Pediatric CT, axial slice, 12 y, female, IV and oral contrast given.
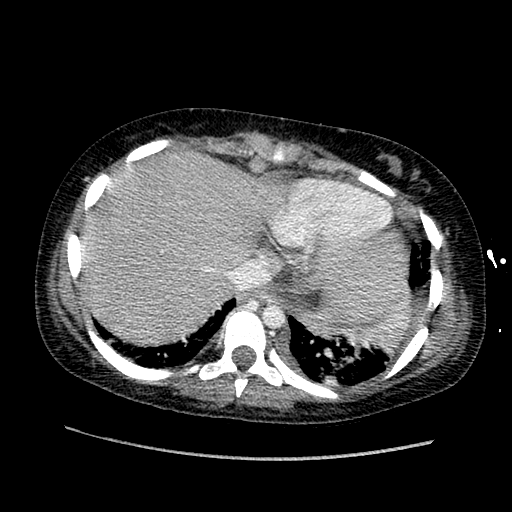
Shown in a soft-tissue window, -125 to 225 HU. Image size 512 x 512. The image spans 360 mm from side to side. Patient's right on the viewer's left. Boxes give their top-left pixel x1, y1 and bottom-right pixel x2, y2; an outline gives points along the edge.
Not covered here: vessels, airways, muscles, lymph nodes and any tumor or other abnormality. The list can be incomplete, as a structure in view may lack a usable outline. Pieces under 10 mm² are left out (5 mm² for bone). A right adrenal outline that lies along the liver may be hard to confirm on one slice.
Anatomy:
- Liver: outline [175, 151, 196, 152, 213, 158, 269, 184, 273, 193, 261, 241, 231, 272, 230, 293, 225, 300, 195, 330, 179, 340, 162, 344, 135, 343, 109, 331, 88, 305, 82, 284, 84, 235, 94, 208, 120, 174, 144, 159]
- Right lung: outline [226, 304, 229, 304, 230, 307, 221, 325, 191, 359, 176, 365, 154, 367, 140, 364, 132, 355, 131, 351, 134, 348, 158, 347, 186, 342, 217, 310, 221, 309]
- Vertebral canal: x1=231 y1=345 x2=256 y2=368
- Esophagus: x1=242 y1=290 x2=259 y2=300
- Heart: outline [297, 176, 337, 180, 384, 198, 393, 210, 388, 227, 364, 245, 332, 255, 306, 255, 282, 249, 272, 234, 272, 204, 281, 187]
- Left lung: outline [291, 318, 301, 323, 315, 336, 327, 340, 343, 339, 356, 350, 362, 348, 381, 350, 387, 356, 385, 368, 377, 375, 353, 385, 342, 384, 331, 376, 320, 381, 310, 379, 301, 370, 289, 349, 288, 321]; x1=408 y1=240 x2=430 y2=288
- Spleen: outline [398, 244, 405, 244, 409, 251, 407, 274, 400, 294, 383, 315, 370, 322, 355, 323, 329, 311, 324, 289, 335, 276, 369, 265]
- Left breast: outline [362, 133, 405, 146, 430, 162, 453, 186, 454, 195, 451, 201, 443, 208, 431, 207, 365, 170, 354, 154, 355, 140]
- Bone: x1=67 y1=235 x2=81 y2=277; outline [101, 175, 106, 175, 110, 179, 110, 183, 104, 188, 101, 195, 96, 201, 86, 208, 85, 197, 87, 191, 93, 182]; outline [91, 331, 117, 354, 129, 362, 143, 368, 162, 370, 170, 373, 166, 377, 157, 380, 144, 380, 133, 378, 126, 375, 112, 365, 99, 352, 90, 336, 89, 333]; outline [162, 140, 166, 141, 166, 145, 159, 151, 129, 162, 126, 160, 134, 150, 141, 146]; outline [242, 310, 253, 315, 261, 323, 265, 336, 263, 358, 268, 366, 276, 367, 270, 359, 270, 352, 273, 350, 294, 373, 309, 382, 327, 388, 336, 394, 336, 397, 316, 396, 287, 383, 283, 379, 279, 385, 271, 384, 259, 374, 250, 371, 256, 360, 256, 353, 251, 347, 244, 344, 235, 347, 231, 352, 231, 359, 236, 367, 235, 371, 223, 372, 209, 379, 202, 379, 199, 376, 200, 370, 208, 364, 214, 364, 223, 355, 225, 326, 229, 317]; x1=234 y1=378 x2=247 y2=396; x1=274 y1=152 x2=282 y2=159; outline [362, 172, 367, 173, 386, 185, 394, 194, 385, 194, 361, 181, 358, 178]; outline [422, 328, 426, 328, 427, 337, 415, 355, 403, 367, 390, 376, 386, 377, 412, 338]; outline [421, 212, 433, 222, 441, 236, 441, 244, 438, 248, 436, 248, 428, 238, 420, 215]; x1=429 y1=270 x2=443 y2=306
- Body surface (skin): outline [180, 108, 237, 110, 366, 132, 406, 146, 438, 168, 463, 200, 486, 258, 485, 330, 479, 350, 465, 374, 444, 391, 366, 419, 290, 427, 271, 422, 199, 417, 151, 407, 87, 383, 59, 364, 42, 339, 34, 305, 38, 248, 52, 199, 75, 161, 98, 139, 138, 118]